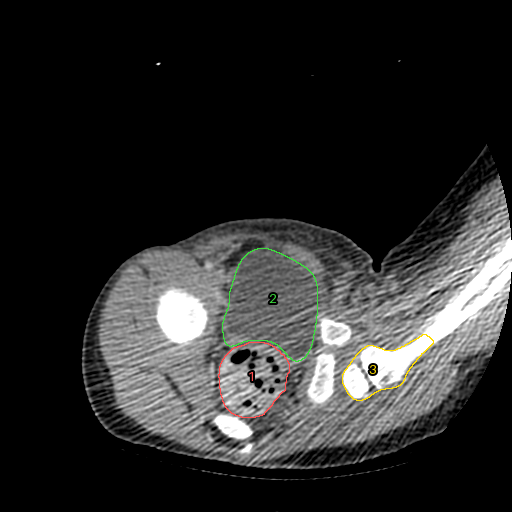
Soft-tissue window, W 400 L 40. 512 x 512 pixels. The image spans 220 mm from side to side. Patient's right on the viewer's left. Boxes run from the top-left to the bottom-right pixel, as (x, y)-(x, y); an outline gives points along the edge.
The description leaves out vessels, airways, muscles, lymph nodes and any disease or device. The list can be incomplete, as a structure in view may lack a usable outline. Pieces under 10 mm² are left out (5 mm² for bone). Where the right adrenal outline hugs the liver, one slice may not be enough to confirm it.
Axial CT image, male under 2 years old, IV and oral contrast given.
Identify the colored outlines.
1: rectum
2: urinary bladder
3: left femoral head
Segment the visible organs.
- Rectum: outline (248, 342) (264, 342) (274, 346) (289, 363) (285, 390) (264, 414) (255, 417) (241, 417) (231, 413) (222, 401) (219, 388) (218, 374) (222, 359) (232, 348)
- Urinary bladder: outline (257, 248) (268, 248) (295, 260) (315, 278) (315, 330) (311, 347) (301, 360) (292, 360) (276, 344) (266, 340) (248, 340) (232, 346) (224, 341) (222, 322) (236, 269) (241, 259)
- Left femoral head: outline (422, 334) (429, 336) (433, 343) (412, 365) (400, 385) (381, 389) (362, 400) (353, 399) (347, 393) (342, 383) (342, 374) (362, 348) (373, 345) (385, 350) (394, 350)
- Other bones: (156, 290)-(206, 343); (214, 415)-(251, 438); (308, 354)-(334, 402); (321, 319)-(350, 345); outline (508, 239) (510, 240) (511, 248) (508, 260) (510, 262) (508, 280) (486, 304) (468, 316) (451, 332) (435, 341) (425, 331) (437, 320) (438, 313) (450, 306) (472, 280) (488, 266) (487, 262) (506, 246)
- Skin surface: outline (482, 153) (486, 153) (493, 163) (505, 202) (511, 240) (510, 297) (491, 353) (443, 428) (399, 449) (368, 459) (336, 465) (310, 463) (304, 467) (288, 468) (242, 465) (131, 441) (115, 435) (100, 420) (90, 401) (84, 378) (84, 336) (90, 313) (121, 262) (153, 248) (166, 250) (227, 222) (285, 219) (344, 236) (367, 254) (373, 268) (378, 270) (392, 250) (414, 231)